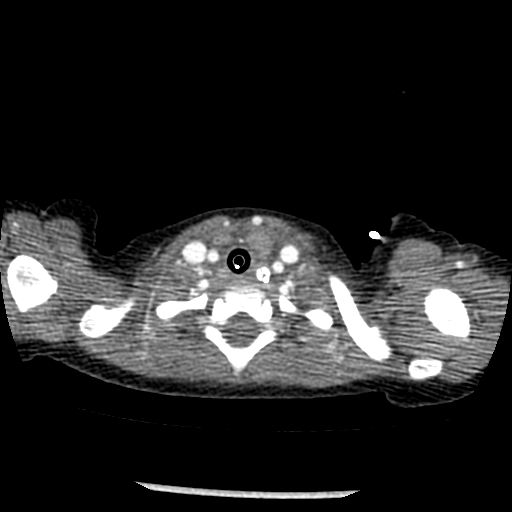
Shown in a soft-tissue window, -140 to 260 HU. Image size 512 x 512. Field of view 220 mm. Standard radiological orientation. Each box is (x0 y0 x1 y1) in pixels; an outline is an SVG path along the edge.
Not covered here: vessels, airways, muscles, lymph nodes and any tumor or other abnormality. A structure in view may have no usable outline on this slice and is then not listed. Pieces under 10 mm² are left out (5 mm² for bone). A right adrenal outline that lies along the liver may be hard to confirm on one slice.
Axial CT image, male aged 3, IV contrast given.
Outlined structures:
- Spinal canal: outline M242 314L248 316L252 320L255 327L254 333L248 341L244 343H235L228 339L225 334L224 327L226 321L230 317Z
- Esophagus: (251 261 271 283)
- Bones: outline M20 255L29 256L40 263L57 284L55 292L44 302L30 307L25 311H21L17 306L7 281V270L9 265Z; outline M129 301L132 302L130 308L123 315L118 323L105 333L96 337H92L86 335L80 329L79 324L82 318L92 306L101 305L107 310H109L112 308H118Z; outline M204 293L207 296V301L203 308L185 309L167 319L161 318L156 312L157 307L163 302L171 300L186 302L193 300Z; outline M207 326L216 328L220 332L225 342L232 348L248 347L262 332L269 329H271L275 334L273 336L274 339L256 352L244 366L239 369H236L226 355L206 336L204 330Z; outline M244 287H247L248 289L253 288L262 292L263 298L265 300H269L272 312L270 320L268 322H260L246 311H237L229 316L224 323H213L210 320V316L212 315L214 302L218 298H221L225 301L224 294L226 292L233 288L241 289Z; (278 295 295 312); (305 309 332 330); outline M331 277L337 278L346 287L365 323L371 328L376 327L378 329L379 336L385 341V344L389 348L387 357L380 360L370 357L349 334L330 285Z; (409 359 441 378); outline M437 288L447 289L461 299V302L466 309L469 324L468 334L464 338L442 333L428 318V315L425 312V298L433 289Z
- Skin surface: outline M61 200H76L87 205L94 214L99 238L110 247L119 246L148 230L210 210L255 207L312 221L326 229L349 253L360 256L394 219L412 216L510 259V305L476 383L463 396L438 405L403 407L370 394L307 399H216L131 389L55 361L26 354L18 346L1 306L4 300L0 282L1 212L15 202L50 203Z